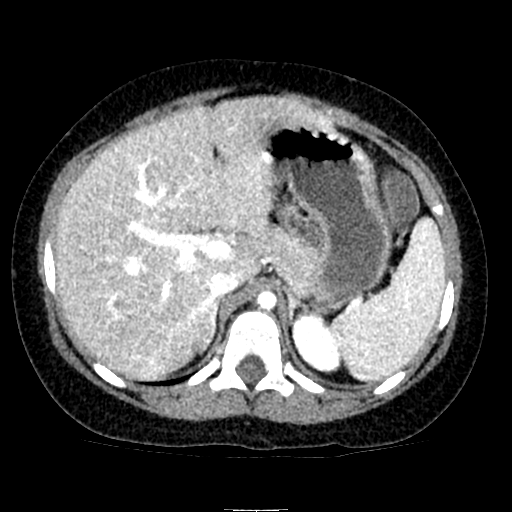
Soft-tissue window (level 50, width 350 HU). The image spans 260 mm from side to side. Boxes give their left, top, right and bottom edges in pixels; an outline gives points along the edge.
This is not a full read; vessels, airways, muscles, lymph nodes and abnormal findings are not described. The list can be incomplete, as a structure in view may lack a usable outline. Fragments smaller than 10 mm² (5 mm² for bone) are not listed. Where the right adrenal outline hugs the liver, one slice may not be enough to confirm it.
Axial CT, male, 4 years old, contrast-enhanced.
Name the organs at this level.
Liver, right adrenal gland, duodenum, spinal canal, stomach, pancreas, small intestine, left adrenal gland, left kidney, spleen and large intestine.
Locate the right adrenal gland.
Outline (215, 304) (217, 304) (215, 330) (209, 344) (201, 353) (200, 350) (211, 330) (211, 324) (208, 320) (208, 316) (212, 307).
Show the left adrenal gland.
Outline (283, 285) (292, 295) (308, 307) (308, 309) (302, 307) (294, 307) (292, 322) (289, 325) (289, 299) (282, 288).
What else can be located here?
- Liver: outline (262, 96) (285, 98) (308, 106) (327, 117) (335, 128) (281, 123) (260, 139) (261, 156) (272, 183) (272, 202) (260, 270) (244, 283) (226, 272) (212, 276) (209, 284) (215, 300) (206, 316) (209, 330) (196, 353) (181, 367) (160, 375) (135, 375) (104, 363) (76, 336) (60, 297) (55, 238) (58, 213) (66, 194) (102, 153) (137, 130) (191, 108) (210, 108) (227, 100) with a hole (222, 217) (233, 219) (240, 225) (238, 233) (226, 240) (214, 233) (215, 224)
- Duodenum: left=216, top=219, right=238, bottom=238
- Spinal canal: left=237, top=355, right=264, bottom=382
- Stomach: outline (288, 124) (314, 126) (339, 133) (365, 152) (372, 165) (375, 193) (390, 232) (389, 255) (378, 279) (370, 286) (349, 294) (328, 311) (316, 309) (311, 302) (313, 276) (324, 247) (322, 228) (294, 197) (287, 181) (279, 181) (272, 175) (262, 151) (265, 135) (278, 126)
- Pancreas: outline (271, 225) (280, 227) (299, 244) (312, 250) (318, 256) (311, 277) (309, 293) (304, 299) (300, 297) (289, 284) (272, 256) (265, 254) (266, 235)
- Small intestine: outline (282, 202) (289, 202) (295, 205) (302, 214) (311, 217) (316, 222) (322, 237) (321, 249) (319, 251) (297, 240) (277, 222) (275, 207) (277, 204)
- Left kidney: left=292, top=312, right=339, bottom=370
- Spleen: outline (425, 216) (433, 220) (438, 229) (445, 264) (436, 316) (421, 345) (402, 366) (373, 379) (358, 379) (351, 374) (340, 353) (331, 323) (389, 285) (410, 243) (415, 224)
- Large intestine: left=380, top=165, right=419, bottom=231
- Skeleton: left=43, top=243, right=55, bottom=291; left=94, top=363, right=124, bottom=386; left=188, top=358, right=219, bottom=385; outline (258, 311) (270, 317) (278, 329) (281, 372) (283, 377) (293, 385) (292, 391) (286, 396) (272, 388) (256, 389) (257, 384) (268, 373) (268, 370) (264, 360) (252, 351) (246, 353) (234, 368) (245, 389) (230, 387) (213, 390) (210, 382) (222, 371) (222, 359) (232, 326) (240, 315); outline (287, 363) (289, 363) (295, 371) (320, 386) (323, 389) (323, 391) (311, 392) (301, 386) (288, 374) (284, 373) (284, 367); left=375, top=372, right=404, bottom=393; outline (449, 282) (451, 282) (453, 288) (453, 304) (447, 322) (440, 328) (438, 326) (441, 312) (441, 304) (443, 301) (445, 289)
- Outer skin contour: outline (206, 58) (299, 62) (334, 70) (375, 86) (399, 100) (424, 122) (461, 179) (477, 214) (485, 246) (487, 309) (484, 332) (473, 367) (456, 397) (434, 421) (412, 437) (390, 447) (371, 450) (326, 447) (258, 451) (232, 447) (157, 447) (123, 442) (98, 435) (75, 421) (51, 397) (34, 370) (18, 330) (11, 275) (14, 227) (30, 181) (74, 123) (116, 88) (158, 68)